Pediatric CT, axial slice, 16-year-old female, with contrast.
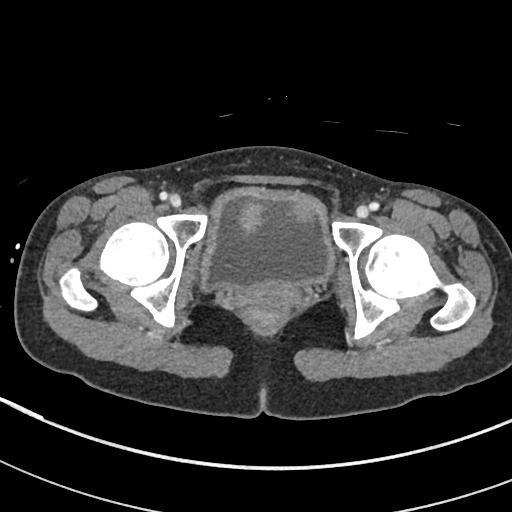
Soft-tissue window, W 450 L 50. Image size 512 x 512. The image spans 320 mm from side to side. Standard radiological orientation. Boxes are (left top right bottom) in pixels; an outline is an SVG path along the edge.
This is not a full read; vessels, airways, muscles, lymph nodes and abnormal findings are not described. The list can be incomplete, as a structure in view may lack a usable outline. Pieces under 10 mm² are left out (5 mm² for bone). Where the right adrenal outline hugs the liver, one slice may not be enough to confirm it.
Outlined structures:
Right femoral head: outline M71 268H76L79 271V279L83 288L97 302L96 307L91 311H85L72 307L64 300L61 294L59 280Z; outline M130 222H145L153 226L164 236L168 246V260L162 273L155 280L142 285L122 283L106 274L100 267L101 253L108 238L116 229Z. Urinary bladder at outline M242 186L296 191L323 202L328 212L336 260L335 270L328 280L303 286H266L245 290L224 287L200 291L199 265L212 204L226 190Z. Uterus and cervix at (234 288 299 305). Rectum at (241 305 291 337). Left femoral head at outline M391 234L408 236L417 241L426 252L429 264L442 284L459 283L474 296L473 311L460 326L440 331L430 324L431 317L448 299V294L437 287L411 297L392 298L380 294L371 286L365 273L370 249L378 240Z. Other bones at outline M176 214L204 215L207 221L202 237L186 248L174 300V324L167 327L157 322L151 312L132 297L131 292L136 286L156 282L171 275L176 260V248L173 240L157 224V219Z; outline M335 221L363 223L377 227L382 231L381 235L365 246L357 257L359 282L364 290L375 291L382 296L394 299L399 306L396 312L383 319L370 333L360 338L354 337L356 306L349 256L335 242L332 232V224Z. Skin surface: outline M242 146H284L304 150L388 180L441 190L482 212L510 243V368L452 393L418 399L393 409L334 419L290 421L266 414L249 419L214 417L131 401L49 369L26 352L14 323L16 272L24 243L36 220L51 202L74 186L102 174L158 166Z.